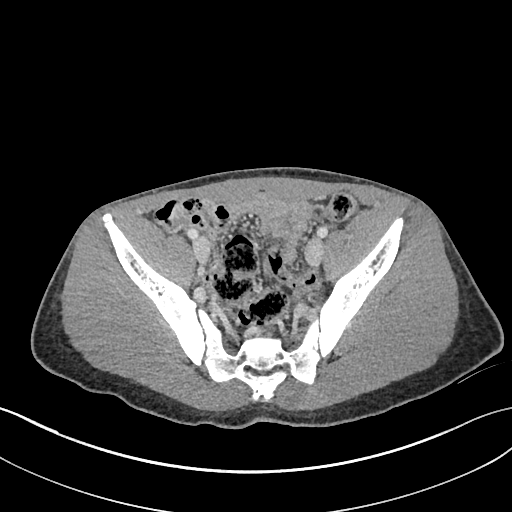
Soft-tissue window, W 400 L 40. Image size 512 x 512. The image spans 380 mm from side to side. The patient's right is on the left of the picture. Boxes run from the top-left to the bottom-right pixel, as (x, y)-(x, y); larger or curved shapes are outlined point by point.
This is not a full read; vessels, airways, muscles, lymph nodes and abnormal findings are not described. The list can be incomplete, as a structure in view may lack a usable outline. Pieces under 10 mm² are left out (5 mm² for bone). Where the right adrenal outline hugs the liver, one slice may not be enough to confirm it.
Axial CT image, 15 y, boy, with contrast.
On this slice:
Small intestine: outline (262, 190) (285, 201) (308, 200) (323, 205) (319, 218) (311, 221) (307, 226) (295, 249) (297, 258) (290, 265) (285, 264) (283, 240) (279, 237) (264, 240) (260, 233) (261, 220) (253, 213) (237, 217) (215, 241) (211, 240) (206, 233) (210, 225) (208, 205) (210, 202) (242, 203); about 21.1 cm² on this slice
Large intestine: (152, 196)-(208, 234); outline (237, 232) (263, 245) (280, 240) (287, 272) (316, 269) (321, 277) (318, 289) (297, 296) (288, 312) (267, 330) (240, 326) (232, 310) (202, 281) (223, 243); (325, 191)-(358, 223); about 51.3 cm² on this slice
Skeleton: outline (107, 213) (140, 257) (161, 276) (183, 289) (195, 303) (200, 325) (198, 311) (202, 310) (207, 315) (220, 333) (224, 351) (230, 356) (236, 356) (244, 342) (254, 338) (279, 340) (285, 352) (296, 350) (310, 326) (319, 320) (320, 311) (336, 282) (361, 262) (396, 219) (402, 219) (402, 228) (392, 264) (370, 290) (335, 345) (324, 356) (317, 347) (319, 359) (313, 381) (307, 383) (294, 377) (287, 361) (264, 369) (246, 364) (242, 369) (255, 377) (268, 377) (277, 372) (286, 375) (268, 399) (262, 394) (255, 399) (253, 389) (237, 377) (225, 381) (212, 378) (205, 364) (208, 357) (206, 345) (199, 365) (188, 357) (156, 305) (120, 263) (103, 220)
Outer skin contour: outline (275, 167) (311, 168) (364, 178) (410, 194) (428, 206) (445, 228) (499, 322) (503, 337) (499, 351) (469, 375) (435, 393) (379, 415) (333, 427) (291, 427) (260, 422) (224, 429) (178, 423) (136, 409) (112, 395) (89, 391) (50, 372) (37, 361) (32, 352) (31, 335) (38, 308) (72, 237) (92, 212) (134, 194) (201, 176)